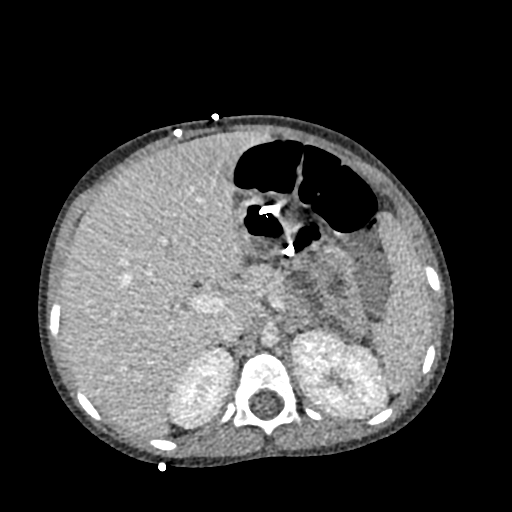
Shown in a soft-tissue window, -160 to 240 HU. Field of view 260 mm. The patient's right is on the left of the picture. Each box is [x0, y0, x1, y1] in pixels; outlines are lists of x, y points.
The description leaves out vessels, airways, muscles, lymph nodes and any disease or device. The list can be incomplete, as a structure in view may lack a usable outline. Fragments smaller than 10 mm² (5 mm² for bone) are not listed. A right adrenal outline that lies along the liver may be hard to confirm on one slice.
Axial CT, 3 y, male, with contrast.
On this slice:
The spinal canal is at [249, 389, 284, 419]. Liver: outline 228,131 271,135 245,147 233,160 229,172 233,216 239,239 248,255 236,280 251,302 251,319 239,341 232,345 212,345 192,357 178,371 164,399 168,431 163,437 150,439 101,412 70,373 60,327 66,259 90,204 119,172 162,148. Spleen at outline 385,211 402,223 419,249 432,312 431,341 425,358 412,381 395,394 390,392 370,332 386,311 393,285 378,223 379,214. Stomach: outline 252,194 279,196 288,200 295,210 293,226 282,237 273,252 264,259 255,259 249,254 242,241 236,218 239,201. The pancreas is at [239, 262, 285, 299]. The small intestine is at outline 302,216 315,219 354,260 358,292 370,320 367,334 360,341 346,341 314,327 287,325 282,319 281,311 287,301 283,285 287,276 268,259 296,225 298,217. Large intestine: outline 280,136 305,140 334,152 358,170 377,192 380,199 377,228 391,273 389,296 378,320 371,319 364,306 356,260 310,211 275,193 236,194 232,191 231,171 239,154 252,144. The right kidney is at outline 215,346 226,349 234,363 229,397 222,409 209,422 195,427 180,427 171,421 166,413 165,401 168,392 176,376 188,362. Left kidney: outline 312,329 347,343 357,343 376,355 389,396 381,411 363,418 346,419 327,415 308,401 294,378 289,350 297,335. Skeleton: [50, 305, 59, 334]; [78, 393, 99, 419]; [151, 439, 175, 450]; outline 261,354 274,357 284,367 295,400 295,412 299,419 294,418 287,423 280,423 269,433 255,424 236,425 234,423 234,418 238,412 236,408 227,420 222,421 228,405 231,403 236,406 235,395 240,385 245,364 251,358 with a hole 259,387 274,389 284,399 284,408 271,420 260,420 249,410 248,398; [306, 409, 320, 419]; [369, 409, 391, 424]; [423, 346, 434, 372]; [426, 267, 439, 289]. Outer skin contour at outline 242,115 283,116 342,134 374,155 408,190 433,228 449,274 453,297 449,357 437,388 417,415 397,431 367,445 326,455 265,457 210,467 159,466 126,455 94,435 70,411 54,386 42,352 38,327 38,289 44,252 56,218 70,192 106,154 157,128 209,117.